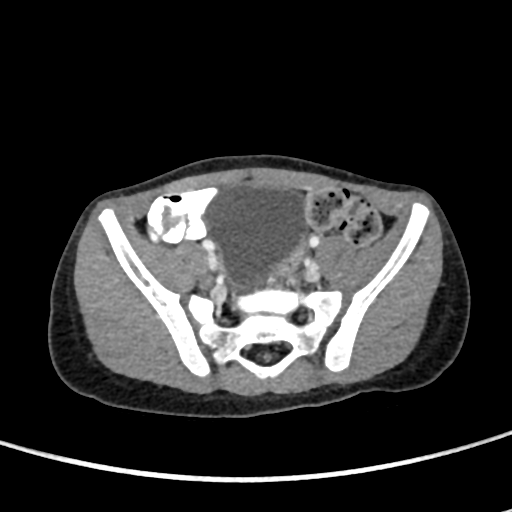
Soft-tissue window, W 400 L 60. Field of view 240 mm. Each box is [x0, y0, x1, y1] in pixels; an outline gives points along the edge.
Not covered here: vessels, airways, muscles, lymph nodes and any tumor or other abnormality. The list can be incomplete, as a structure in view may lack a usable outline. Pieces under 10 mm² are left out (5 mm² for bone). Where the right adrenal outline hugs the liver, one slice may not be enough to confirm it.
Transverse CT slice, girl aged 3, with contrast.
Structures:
Small bowel: outline 205,187 217,188 217,193 206,204 202,213 201,218 205,227 205,235 195,240 184,239 174,245 162,246 153,243 146,229 146,216 153,201 165,192 192,191
Gonad: [198, 273, 215, 290]
Bladder: outline 237,183 277,186 300,192 304,198 303,213 307,225 300,243 275,264 263,287 246,294 235,293 227,285 224,257 209,236 203,220 212,199 225,187
Large bowel: outline 306,238 307,252 301,262 300,267 295,272 285,277 273,276 272,272 274,268 280,262 294,253; outline 330,186 343,186 362,194 377,210 382,222 382,232 380,237 369,246 357,249 338,229 332,228 321,233 310,226 305,214 306,195 309,192
Bone: outline 105,209 113,211 129,244 145,268 167,290 179,295 179,304 209,368 205,375 193,373 182,361 175,342 157,311 124,271 98,218; outline 265,290 293,292 303,297 317,291 338,291 341,301 339,310 312,352 296,357 278,374 261,378 236,359 218,361 210,345 202,340 202,325 188,306 193,295 210,300 213,304 213,323 226,329 236,328 256,314 282,317 297,328 303,328 314,320 314,310 302,302 284,314 263,310 250,313 239,306 241,297 with a hole 272,340 288,341 294,348 273,366 257,366 238,354 246,344; outline 415,203 425,206 429,212 421,233 402,266 367,307 359,323 347,366 333,371 325,363 327,346 338,331 354,294 365,287 391,257 404,234 412,206
Body surface (skin): outline 247,154 285,155 329,164 371,178 414,186 435,200 459,246 470,291 469,319 463,343 454,360 436,379 409,391 367,393 320,407 239,421 195,421 125,413 76,392 61,379 48,348 50,295 62,252 87,206 107,192 191,162